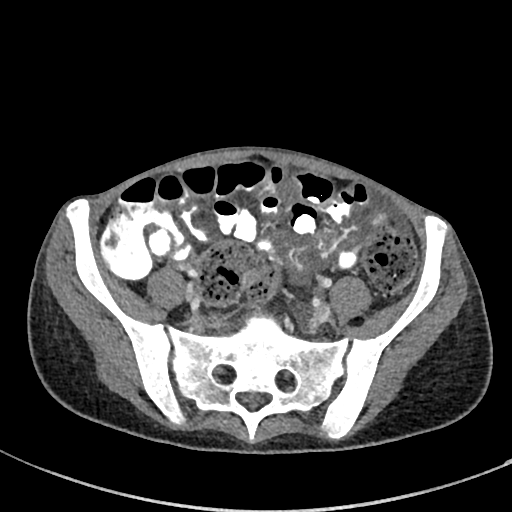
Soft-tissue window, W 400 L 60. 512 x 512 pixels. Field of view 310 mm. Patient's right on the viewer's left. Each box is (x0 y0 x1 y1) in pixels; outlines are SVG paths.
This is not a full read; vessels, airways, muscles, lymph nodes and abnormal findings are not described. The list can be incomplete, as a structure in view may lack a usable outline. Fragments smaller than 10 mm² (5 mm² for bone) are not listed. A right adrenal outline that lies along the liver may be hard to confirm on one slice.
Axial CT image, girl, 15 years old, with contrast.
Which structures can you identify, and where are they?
Small bowel at outline M242 159H260L324 173L335 180L338 191L355 180L364 182L387 201L391 212L364 233L359 260L352 268L319 271L306 286L290 284L278 263L268 260L249 242L232 237L213 240L193 262L155 261L144 228L119 204V195L145 176Z. The large bowel is at outline M116 207L138 223L143 231L145 244L152 260V268L142 278L133 280L122 278L112 272L102 259L99 248L100 236L111 210Z; outline M221 239L244 242L267 262L278 267L282 277L281 284L269 302L249 307L245 290L229 307H217L201 300L197 287L199 257L206 248Z; outline M387 216L395 218L400 223L416 248L414 275L408 283L394 292H385L375 287L370 281L363 263V246L366 234L376 223Z. Bone: outline M82 199L87 201L89 207L88 233L95 263L116 305L134 320L163 326L169 342L166 362L168 378L183 418L178 423L172 421L149 396L127 332L117 317L84 285L78 274L74 234L66 214L70 204Z; outline M262 317L271 319L283 333L297 339L322 343L347 338V345L340 362L343 373L333 380L329 394L320 403L307 410L294 408L264 416L250 439L239 414L230 410L201 409L195 399L182 392L174 370L175 346L169 328L198 336L230 337L244 329L250 319Z with a hole M219 363L228 364L236 371V377L230 384H221L212 377L211 371Z with a hole M284 368L296 378L297 385L291 393L279 390L274 381L277 372Z with a hole M249 389L268 392L272 400L258 411L249 412L235 400L238 391Z; outline M427 216L438 218L446 226L437 289L427 305L381 351L363 405L351 427L344 435L331 437L328 434L330 430L323 426L324 418L329 405L345 385L347 357L354 339H374L389 330L404 313L417 291L425 262Z. Body surface (skin) at outline M250 146L294 150L345 166L435 212L452 227L481 290L493 350L487 389L467 414L440 429L363 449L251 455L197 451L129 435L77 415L47 391L30 356L26 315L36 258L59 210L77 196L114 188L117 183L151 167L157 168L208 150Z.